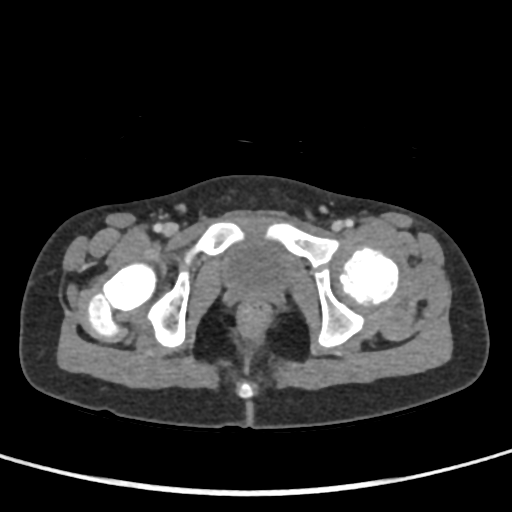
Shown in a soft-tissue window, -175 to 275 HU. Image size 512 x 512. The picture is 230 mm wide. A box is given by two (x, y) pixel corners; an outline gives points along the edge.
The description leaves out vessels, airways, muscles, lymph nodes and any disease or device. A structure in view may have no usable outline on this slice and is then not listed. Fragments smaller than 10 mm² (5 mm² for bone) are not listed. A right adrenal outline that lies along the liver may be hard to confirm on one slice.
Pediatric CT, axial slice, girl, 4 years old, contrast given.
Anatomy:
The urinary bladder is at outline (249, 239) (265, 239) (275, 242) (290, 254) (293, 260) (293, 274) (287, 285) (279, 289) (262, 290) (233, 286) (224, 280) (221, 267) (226, 253) (235, 244). Rectum: (237, 299)-(273, 347). Right proximal femur at outline (137, 262) (145, 262) (155, 270) (155, 290) (148, 299) (137, 307) (129, 310) (115, 308) (111, 316) (117, 329) (112, 335) (103, 335) (91, 323) (88, 316) (88, 306) (96, 293) (102, 289) (114, 274) (122, 268). The left femoral head is at outline (363, 247) (377, 250) (392, 260) (398, 268) (397, 288) (388, 300) (380, 304) (362, 304) (349, 296) (340, 284) (340, 272) (345, 261) (353, 252). The other bones are at (148, 272)-(189, 347); outline (216, 223) (232, 223) (236, 225) (242, 232) (243, 237) (232, 242) (221, 252) (214, 255) (208, 254) (203, 250) (198, 250) (192, 253) (189, 257) (189, 260) (187, 261) (186, 259) (188, 255) (196, 246) (205, 232) (209, 227); (241, 384)-(251, 396); outline (274, 224) (288, 224) (312, 236) (335, 240) (338, 243) (338, 246) (325, 263) (314, 267) (308, 258) (291, 252) (280, 240) (267, 235) (268, 229); outline (325, 269) (329, 273) (329, 287) (333, 296) (363, 319) (363, 323) (359, 330) (340, 344) (328, 347) (322, 345) (318, 340) (322, 330) (322, 305) (315, 275) (317, 272) (321, 272). The skin surface is at outline (243, 174) (288, 178) (341, 194) (385, 202) (415, 212) (439, 226) (467, 260) (483, 301) (489, 343) (485, 364) (476, 379) (457, 393) (402, 413) (329, 429) (291, 432) (235, 428) (190, 431) (152, 427) (106, 413) (74, 409) (34, 387) (20, 361) (19, 318) (30, 272) (51, 235) (71, 217) (97, 206) (150, 198) (211, 178).